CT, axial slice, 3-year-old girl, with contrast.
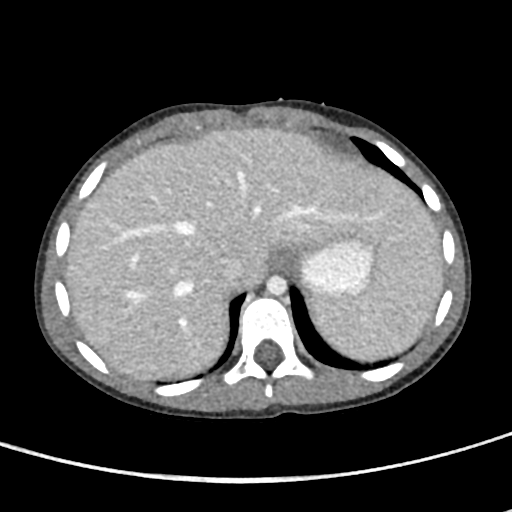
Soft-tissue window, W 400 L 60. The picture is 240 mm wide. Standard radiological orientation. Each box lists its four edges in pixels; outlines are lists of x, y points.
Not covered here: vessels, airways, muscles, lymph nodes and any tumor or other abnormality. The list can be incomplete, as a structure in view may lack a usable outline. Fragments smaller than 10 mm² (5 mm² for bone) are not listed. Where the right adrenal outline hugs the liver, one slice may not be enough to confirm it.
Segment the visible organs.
Liver: outline (248, 127) (303, 135) (317, 144) (379, 168) (420, 199) (439, 236) (426, 230) (401, 229) (390, 233) (375, 247) (359, 232) (334, 235) (312, 245) (274, 240) (267, 248) (265, 277) (253, 285) (237, 287) (225, 297) (224, 341) (219, 355) (209, 367) (187, 377) (166, 380) (135, 379) (119, 373) (90, 344) (78, 325) (68, 298) (66, 265) (80, 213) (102, 183) (140, 153) (156, 146) (184, 144) (209, 133); 113.6 cm². The right lung is at left=230, top=298, right=242, bottom=336. The esophagus is at left=270, top=253, right=287, bottom=272. The left lung is at outline (292, 288) (296, 288) (301, 294) (309, 317) (320, 336) (335, 351) (353, 361) (356, 364) (354, 366) (349, 368) (339, 368) (327, 365) (317, 360) (308, 352) (300, 339) (292, 316) (290, 299) (290, 291); outline (355, 138) (365, 140) (377, 147) (391, 162) (408, 177) (417, 190) (408, 186) (385, 170) (367, 160) (354, 143) (353, 140); 5.6 cm². Stomach at outline (349, 233) (360, 233) (373, 248) (373, 273) (369, 286) (347, 298) (321, 297) (304, 289) (294, 272) (296, 257) (311, 246); 9.1 cm². Spleen at outline (400, 231) (429, 232) (437, 239) (443, 261) (437, 301) (421, 337) (409, 349) (378, 361) (352, 359) (333, 349) (323, 338) (311, 318) (305, 293) (327, 300) (348, 300) (362, 293) (372, 285) (379, 245); 23.7 cm². Bones: left=55, top=282, right=69, bottom=315; left=56, top=222, right=70, bottom=255; left=77, top=342, right=107, bottom=373; left=79, top=162, right=105, bottom=198; left=156, top=380, right=200, bottom=396; outline (261, 298) (273, 299) (285, 309) (292, 329) (295, 355) (311, 372) (310, 378) (296, 374) (274, 377) (275, 369) (285, 359) (285, 356) (277, 342) (270, 337) (265, 337) (256, 345) (253, 353) (253, 360) (264, 371) (265, 377) (258, 378) (248, 375) (231, 384) (225, 381) (225, 374) (237, 364) (243, 352) (241, 331) (243, 313) (252, 302); left=362, top=363, right=402, bottom=381; left=376, top=142, right=404, bottom=166; left=422, top=184, right=440, bottom=210; left=435, top=291, right=451, bottom=325; left=443, top=231, right=454, bottom=263. The skin surface is at outline (277, 99) (327, 104) (369, 120) (408, 148) (444, 188) (461, 221) (471, 268) (469, 306) (455, 341) (429, 371) (388, 399) (364, 409) (327, 416) (286, 415) (240, 423) (172, 419) (132, 407) (93, 386) (52, 350) (41, 331) (35, 310) (37, 255) (48, 220) (64, 190) (100, 147) (152, 112) (186, 103) (246, 104).